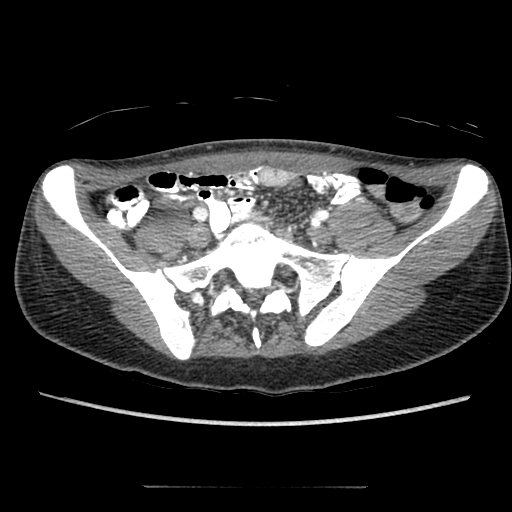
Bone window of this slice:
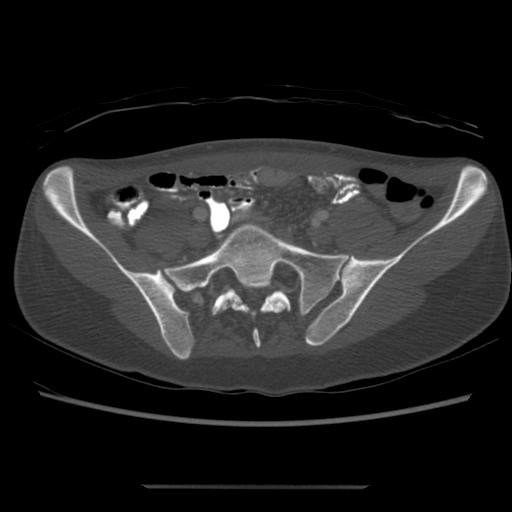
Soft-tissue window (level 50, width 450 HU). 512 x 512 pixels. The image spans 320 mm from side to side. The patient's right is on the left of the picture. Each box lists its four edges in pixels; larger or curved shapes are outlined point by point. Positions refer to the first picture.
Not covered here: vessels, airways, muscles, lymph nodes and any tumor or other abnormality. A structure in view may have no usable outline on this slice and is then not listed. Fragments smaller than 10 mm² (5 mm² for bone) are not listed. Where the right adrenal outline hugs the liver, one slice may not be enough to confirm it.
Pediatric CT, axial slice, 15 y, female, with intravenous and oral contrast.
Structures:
The large bowel is at outline (126, 184) (143, 185) (154, 192) (153, 202) (146, 215) (136, 227) (129, 231) (120, 230) (104, 221) (106, 205) (103, 198) (105, 193) (109, 189); outline (360, 166) (379, 168) (424, 187) (434, 195) (436, 199) (435, 205) (426, 216) (418, 221) (405, 224) (395, 222) (391, 218) (386, 204) (371, 196) (356, 177) (356, 171); area 17.6 cm². Small bowel at outline (264, 165) (318, 175) (351, 174) (363, 191) (333, 205) (333, 191) (323, 195) (303, 186) (260, 188) (252, 193) (256, 198) (254, 208) (272, 219) (240, 222) (226, 235) (216, 238) (209, 228) (208, 207) (203, 201) (166, 195) (145, 180) (154, 171) (230, 175); area 25.4 cm². Bone: outline (468, 165) (485, 174) (485, 193) (457, 219) (413, 244) (377, 281) (349, 321) (325, 342) (310, 345) (305, 335) (320, 312) (340, 295) (342, 287) (339, 282) (302, 314) (298, 300) (300, 279) (291, 266) (278, 263) (270, 283) (264, 287) (246, 287) (231, 269) (224, 267) (214, 273) (205, 286) (191, 291) (177, 289) (173, 295) (178, 306) (188, 314) (193, 337) (191, 351) (183, 359) (177, 357) (163, 340) (156, 319) (137, 288) (103, 248) (55, 211) (42, 187) (49, 172) (68, 166) (73, 172) (79, 211) (91, 232) (126, 269) (153, 272) (205, 256) (235, 228) (250, 222) (312, 252) (351, 254) (359, 258) (395, 256) (439, 221) (448, 208) (461, 170); left=194, top=294, right=201, bottom=302; outline (226, 288) (233, 289) (250, 310) (239, 311) (232, 308) (227, 308) (217, 313) (214, 313) (212, 311) (214, 301); left=252, top=331, right=260, bottom=345; outline (279, 289) (283, 289) (285, 291) (290, 304) (289, 308) (279, 312) (263, 312) (261, 310) (261, 307) (266, 297) (272, 292). The body surface (skin) is at outline (242, 138) (311, 140) (401, 156) (464, 158) (478, 163) (497, 186) (510, 234) (510, 296) (483, 330) (455, 350) (432, 361) (390, 375) (283, 395) (242, 390) (211, 391) (159, 381) (88, 359) (49, 341) (35, 330) (22, 312) (16, 296) (14, 265) (26, 206) (45, 170) (58, 162) (75, 158) (110, 160) (190, 144).